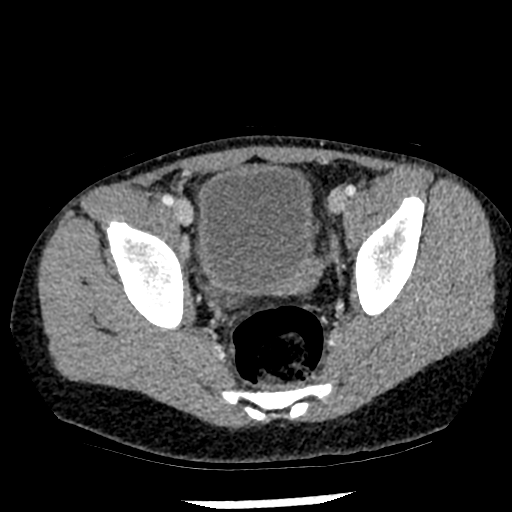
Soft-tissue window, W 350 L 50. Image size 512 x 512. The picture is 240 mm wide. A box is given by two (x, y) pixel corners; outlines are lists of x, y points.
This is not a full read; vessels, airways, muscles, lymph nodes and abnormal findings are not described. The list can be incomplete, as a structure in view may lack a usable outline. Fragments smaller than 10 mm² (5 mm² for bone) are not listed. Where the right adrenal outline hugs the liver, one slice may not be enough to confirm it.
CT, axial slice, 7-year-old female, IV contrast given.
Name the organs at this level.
Small intestine, urinary bladder, rectum and uterus and cervix.
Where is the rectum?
Outline (276, 303) (302, 304) (318, 315) (325, 331) (323, 359) (316, 373) (300, 385) (252, 389) (242, 384) (234, 373) (230, 333) (234, 324) (248, 312).
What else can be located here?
- Small intestine: outline (203, 282) (209, 282) (217, 288) (227, 292) (244, 294) (248, 297) (249, 302) (248, 304) (239, 309) (224, 309) (204, 294) (200, 287) (200, 285)
- Urinary bladder: outline (250, 165) (286, 168) (307, 181) (311, 195) (312, 251) (307, 266) (284, 283) (254, 292) (230, 291) (211, 282) (200, 263) (200, 195) (204, 184) (215, 175)
- Uterus and cervix: outline (314, 256) (318, 256) (324, 261) (325, 268) (321, 279) (311, 292) (297, 296) (276, 296) (272, 294) (274, 288) (282, 286) (299, 276) (309, 266)
- Skeleton: outline (113, 221) (124, 222) (134, 229) (155, 236) (175, 255) (180, 265) (183, 286) (182, 316) (175, 327) (164, 328) (152, 323) (128, 298) (110, 249) (107, 229); outline (325, 384) (329, 384) (331, 386) (330, 391) (326, 395) (322, 397) (319, 397) (312, 393) (304, 395) (281, 408) (265, 408) (241, 395) (234, 403) (230, 403) (223, 396) (223, 392) (271, 393) (290, 391) (302, 389) (309, 386) (318, 386); (245, 407)-(264, 419); (290, 403)-(308, 417); outline (412, 196) (422, 202) (423, 214) (411, 272) (392, 302) (378, 314) (371, 315) (364, 311) (357, 293) (355, 268) (358, 252) (363, 243) (396, 212) (403, 200)
- Outer skin contour: outline (252, 133) (340, 140) (428, 160) (471, 183) (510, 221) (510, 302) (475, 385) (455, 414) (435, 432) (408, 443) (350, 455) (273, 463) (200, 463) (139, 451) (77, 427) (61, 418) (39, 390) (14, 337) (11, 310) (26, 257) (50, 219) (80, 190) (112, 172) (198, 142)